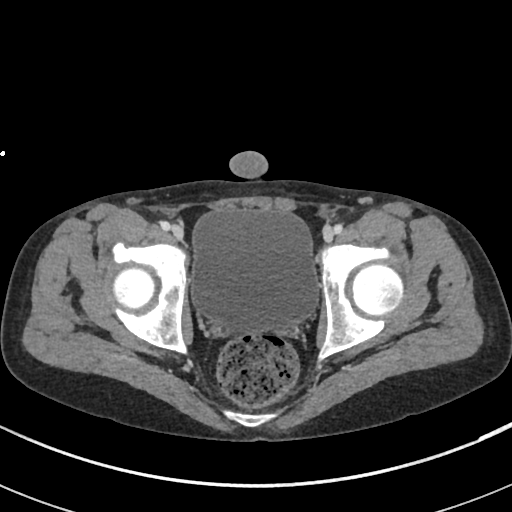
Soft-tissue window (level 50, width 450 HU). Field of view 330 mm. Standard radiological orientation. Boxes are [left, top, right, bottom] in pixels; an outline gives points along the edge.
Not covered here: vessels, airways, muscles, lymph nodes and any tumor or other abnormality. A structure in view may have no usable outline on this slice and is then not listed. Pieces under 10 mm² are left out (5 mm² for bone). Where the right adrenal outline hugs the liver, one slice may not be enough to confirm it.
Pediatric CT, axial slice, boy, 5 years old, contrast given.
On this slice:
- Right femoral head: [113, 267, 153, 307]
- Urinary bladder: outline 222,209 281,210 293,213 305,222 311,234 318,282 317,303 305,319 275,329 249,330 211,319 197,309 191,296 192,233 202,215
- Rectum: outline 252,333 270,333 285,340 295,351 299,366 293,385 281,397 260,408 247,408 234,402 222,390 217,378 218,357 225,344 233,338
- Left femoral head: [352, 265, 403, 314]
- Other bones: outline 118,243 123,244 125,248 167,244 184,254 185,289 181,308 181,334 185,352 161,347 142,339 131,332 119,318 116,309 135,316 151,311 158,304 162,281 157,271 149,264 138,263 131,259 117,262 114,259 113,248; outline 226,412 251,416 262,416 267,414 274,415 256,425 245,425 234,418 230,418 225,413; outline 337,245 387,250 387,257 370,259 352,268 347,274 343,288 344,296 356,315 367,320 381,320 384,323 383,327 370,338 320,359 319,344 326,340 327,333 322,255 328,248
- Skin surface: outline 242,152 259,154 265,160 269,173 278,179 394,194 431,206 458,221 484,251 510,307 510,365 489,383 463,397 388,425 313,441 245,444 179,439 126,427 44,397 10,372 0,353 1,304 16,259 38,228 70,208 109,194 225,178 230,173 233,159